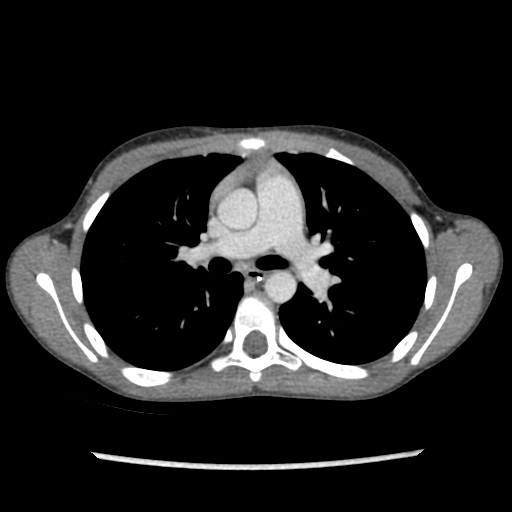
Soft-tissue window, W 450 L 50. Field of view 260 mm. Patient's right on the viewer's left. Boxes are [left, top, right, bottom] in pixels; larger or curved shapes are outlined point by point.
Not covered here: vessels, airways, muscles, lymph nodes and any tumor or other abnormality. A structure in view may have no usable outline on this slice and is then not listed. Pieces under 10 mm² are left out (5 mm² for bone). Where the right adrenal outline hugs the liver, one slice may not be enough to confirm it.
Transverse CT slice, 9 y, girl, IV and oral contrast given.
Outlined structures:
| Label | Position |
|---|---|
| Right lung | outline 209,154 229,154 240,160 211,191 205,229 199,234 199,240 194,245 179,245 174,260 195,270 200,267 206,269 214,258 224,258 231,270 242,276 243,292 225,334 209,353 179,369 139,367 112,350 86,309 80,273 84,242 107,200 133,176 164,160; area 63.6 cm² |
| Thymus | outline 262,156 272,157 285,169 285,171 281,172 275,169 261,169 255,171 239,180 220,197 212,199 211,197 214,190 231,172 246,160; area 2.6 cm² |
| Vertebral canal | [243, 331, 266, 354] |
| Esophagus | [246, 269, 268, 284] |
| Left lung | outline 281,152 319,154 363,171 400,204 421,242 427,277 417,317 396,345 373,361 346,364 318,357 294,342 280,322 280,306 293,296 300,283 321,302 326,299 328,289 339,280 319,263 334,247 328,239 322,240 319,234 309,233 302,193 292,174 277,159; area 53.7 cm² |
| Bone | outline 39,273 44,273 49,276 68,325 76,337 95,356 95,361 92,361 85,354 68,331 61,318 54,299 37,282 36,277; [71, 269, 81, 302]; outline 106,192 108,194 106,199 89,226 86,229 84,229 83,221 87,212 92,205; [84, 324, 106, 356]; [123, 368, 169, 386]; outline 248,301 257,302 273,317 275,342 284,352 294,357 297,356 280,343 280,328 292,342 309,354 335,364 360,368 365,371 366,375 360,378 342,378 313,368 303,360 296,369 273,363 260,370 260,376 256,381 250,377 251,371 240,365 230,364 216,370 212,366 213,362 226,358 233,351 236,337 236,314 with a hole 252,329 258,329 264,333 268,342 267,351 255,359 248,357 241,348 244,337; [240, 138, 264, 149]; [326, 149, 351, 163]; [393, 332, 417, 361]; outline 464,263 468,263 471,265 471,274 459,285 456,290 451,307 443,323 424,350 417,363 413,364 411,362 412,358 428,339 444,314 452,295 456,273 459,267; [412, 214, 428, 246]; [425, 276, 436, 308] |
| Body surface (skin) | outline 282,125 330,126 374,141 405,165 434,202 478,219 493,232 501,248 500,278 483,317 453,352 399,388 372,399 328,401 240,397 160,403 139,401 110,391 57,359 33,337 16,313 6,291 6,263 20,242 61,218 72,207 93,171 111,151 136,136 170,127 |